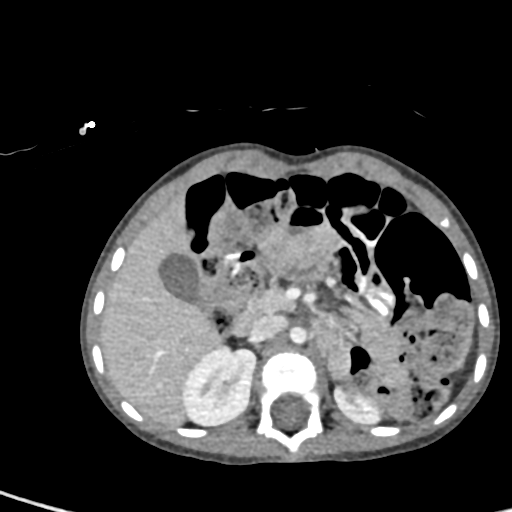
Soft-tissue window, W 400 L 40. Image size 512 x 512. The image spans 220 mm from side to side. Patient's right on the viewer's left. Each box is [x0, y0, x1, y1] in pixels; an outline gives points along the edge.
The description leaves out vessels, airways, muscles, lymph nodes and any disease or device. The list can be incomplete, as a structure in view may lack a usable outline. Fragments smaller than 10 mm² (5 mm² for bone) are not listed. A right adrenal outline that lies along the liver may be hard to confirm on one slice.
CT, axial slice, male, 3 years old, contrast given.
Anatomy:
| Structure | Location |
|---|---|
| Spinal canal | outline 283,399 295,399 300,401 305,406 305,420 300,426 294,429 286,429 280,427 274,421 274,407 279,401 |
| Liver | outline 176,197 179,198 186,250 172,250 164,254 155,264 154,273 162,290 198,312 223,338 223,342 202,355 183,378 181,404 185,420 177,426 163,426 130,404 116,387 104,360 101,325 108,288 131,243 |
| Gallbladder | outline 171,252 183,252 195,260 201,277 201,292 210,307 207,313 203,313 181,302 162,287 156,273 156,266 |
| Pancreas | outline 267,289 277,290 286,298 292,299 295,302 294,308 291,311 279,309 268,313 264,312 260,308 259,302 262,295 |
| Duodenum | outline 254,298 257,298 257,307 261,314 252,322 251,329 247,335 237,336 232,331 233,324 235,320 247,310 248,302; [312, 319, 338, 352] |
| Small intestine | outline 299,206 318,211 327,206 345,211 376,209 390,218 414,209 431,218 453,242 469,277 472,303 444,295 425,313 418,351 401,385 365,369 357,372 348,383 332,382 327,371 327,359 339,345 346,324 349,295 329,274 316,280 280,281 265,269 257,242 |
| Large intestine | outline 229,169 268,176 312,172 325,177 352,170 398,188 405,194 408,207 395,217 375,207 344,209 330,204 322,209 304,204 295,207 256,241 255,251 263,267 265,285 258,295 245,302 244,309 232,320 226,336 207,318 212,306 203,292 200,266 186,241 181,194 195,180; outline 447,296 469,304 474,315 471,344 454,392 448,402 434,413 409,421 394,419 370,392 352,381 357,374 365,371 400,387 420,350 426,313 |
| Right kidney | outline 220,347 228,347 232,352 240,348 247,349 255,355 256,363 245,410 224,423 205,426 196,423 187,415 183,387 191,369 206,354 |
| Left kidney | outline 338,384 354,386 369,394 379,406 381,412 379,421 374,424 366,424 358,423 349,419 340,410 334,398 333,390 334,387 |
| Bones | [92, 346, 103, 372]; [94, 292, 104, 313]; [111, 248, 124, 270]; [122, 402, 141, 420]; [178, 428, 205, 437]; outline 280,353 296,353 304,356 310,361 315,372 315,381 310,390 316,394 318,399 317,410 321,431 313,437 304,439 295,451 277,439 258,432 262,415 262,397 267,391 263,383 262,372 267,362 with a hole 285,391 301,393 312,405 308,426 291,438 273,429 269,416 271,402; [371, 427, 398, 436]; [435, 405, 455, 423]; [463, 254, 477, 278]; [474, 355, 485, 381]; [478, 304, 488, 326] |
| Skin surface | outline 233,143 261,144 296,154 343,145 377,150 426,177 459,211 481,250 491,276 499,314 499,345 485,391 461,422 444,436 412,451 364,461 223,464 170,453 144,441 119,421 101,400 84,365 80,319 90,277 106,242 134,202 168,170 195,154 |